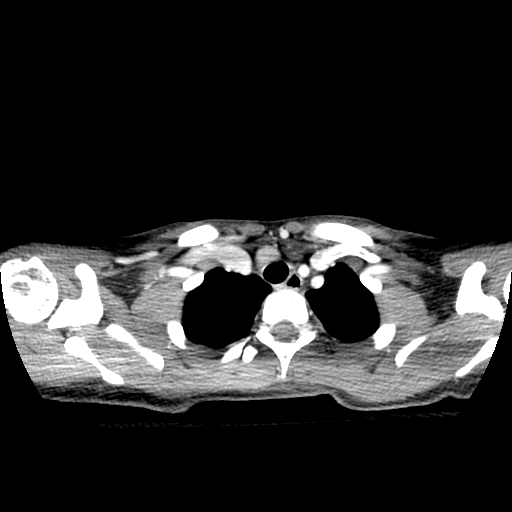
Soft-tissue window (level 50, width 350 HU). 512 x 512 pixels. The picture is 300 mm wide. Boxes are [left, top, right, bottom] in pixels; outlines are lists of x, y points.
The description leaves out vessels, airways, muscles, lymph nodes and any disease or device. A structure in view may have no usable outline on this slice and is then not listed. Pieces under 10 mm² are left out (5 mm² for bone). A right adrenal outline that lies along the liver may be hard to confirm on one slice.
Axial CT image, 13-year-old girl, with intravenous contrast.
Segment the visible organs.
Right lung: outline 217,268 241,276 257,276 268,284 270,289 261,300 244,335 228,343 211,345 195,341 187,335 184,314 190,293 202,285 210,271
Vertebral canal: [273, 320, 297, 342]
Esophagus: [285, 272, 302, 289]
Left lung: outline 339,264 347,267 371,295 377,316 377,325 368,335 348,341 333,335 324,326 307,296 310,291 321,288 326,282 326,273
Bone: outline 34,256 39,258 52,273 57,284 58,296 53,309 46,317 38,322 28,324 16,320 6,306 1,267 10,260 19,259 24,262; outline 81,263 86,264 95,274 99,298 103,308 101,317 97,323 80,325 80,329 72,329 72,326 49,329 47,323 63,300 66,298 76,300 81,296 81,281 75,273 76,266; outline 72,336 77,336 80,338 83,336 88,347 90,348 92,353 97,357 96,359 99,361 100,360 100,363 107,369 114,372 116,371 116,373 123,379 123,383 115,384 106,381 102,377 100,371 94,365 79,357 68,355 68,353 64,350 65,348 63,345 65,341; outline 111,324 116,324 122,327 134,338 141,347 159,354 164,361 162,368 159,370 149,363 142,355 126,342 120,341 109,335 106,331 106,328; [167, 321, 185, 348]; [178, 225, 217, 246]; [182, 272, 203, 291]; [222, 342, 244, 362]; [242, 346, 256, 362]; outline 279,289 290,289 303,297 307,311 307,320 305,325 299,324 298,327 287,319 276,322 268,331 274,340 282,343 294,342 301,335 301,328 306,328 315,334 312,340 292,355 284,377 279,377 281,375 281,364 276,353 256,336 261,326 270,326 262,318 264,303 268,296; [314, 223, 372, 245]; [360, 273, 382, 293]; [374, 323, 395, 348]; outline 423,336 425,338 406,356 402,364 398,366 395,358 399,351 413,339; outline 475,262 481,262 485,266 485,271 480,280 480,287 485,295 493,296 499,302 502,308 502,317 500,320 490,319 481,312 465,312 463,314 459,314 456,310 456,300 463,275 465,271; outline 489,337 496,337 494,347 490,355 478,362 466,373 462,375 456,375 456,372 467,364 476,355 489,339; [503, 274, 509, 301]
Body surface (skin): outline 316,214 362,216 393,228 443,238 510,240 509,299 505,303 493,350 468,397 436,399 363,413 348,409 322,394 209,401 185,413 170,414 119,404 65,403 40,394 10,328 0,283 2,246 33,238 110,238 171,222 205,218 268,221